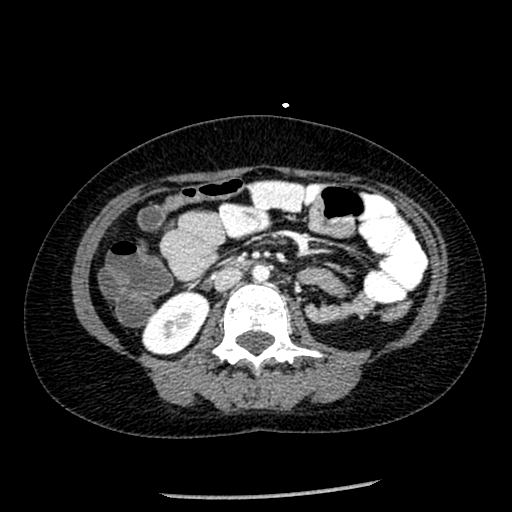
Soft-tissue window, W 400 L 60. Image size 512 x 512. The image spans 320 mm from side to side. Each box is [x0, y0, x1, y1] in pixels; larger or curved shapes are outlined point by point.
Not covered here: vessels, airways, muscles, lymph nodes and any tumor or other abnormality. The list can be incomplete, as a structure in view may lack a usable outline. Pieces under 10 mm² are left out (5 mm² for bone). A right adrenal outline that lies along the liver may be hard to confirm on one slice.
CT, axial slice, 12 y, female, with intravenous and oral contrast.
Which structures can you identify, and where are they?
The duodenum is at [200, 278, 211, 290]; outline 232,260 237,262 243,260 265,260 267,264 254,264 246,272 241,269 233,267 228,267 221,270 220,269 222,266. Small bowel: outline 260,180 301,184 333,182 389,200 410,221 427,257 420,282 398,301 379,303 364,314 326,324 313,323 305,313 307,302 320,307 338,300 317,287 298,281 295,276 298,269 305,266 327,268 355,295 362,288 366,274 376,268 379,254 358,233 340,239 314,232 308,226 306,206 298,213 271,207 267,211 271,224 268,227 225,241 201,277 186,281 177,278 159,248 160,230 189,210 213,209 225,201 248,205 252,199 247,185; [254, 239, 277, 245]. Large bowel at outline 135,236 147,239 149,253 166,265 173,276 173,285 153,303 154,311 144,324 133,329 122,325 116,319 100,292 96,272 104,263 106,251 112,242; outline 235,177 242,178 245,182 245,187 232,197 180,205 171,210 165,216 162,225 153,232 145,231 138,225 136,217 142,207 160,204 167,195 177,192 187,185 203,184; outline 409,299 413,300 414,304 403,317 390,323 380,322 378,319 378,313 381,309 386,306. Right kidney at outline 183,291 196,292 206,298 209,303 205,319 197,333 187,346 176,353 160,355 148,351 142,343 142,335 148,320 167,300. Bone at outline 265,283 273,285 272,289 285,303 286,316 289,317 290,341 299,348 314,350 321,354 320,356 297,355 291,362 287,360 280,362 272,356 261,361 256,368 246,358 231,364 213,352 224,337 224,312 232,294 246,285 261,286 with a hole 252,328 267,331 275,338 275,341 257,357 235,342 238,335. Body surface (skin) at outline 248,114 285,114 362,136 402,158 447,197 471,231 485,277 485,320 469,363 457,380 425,408 390,423 355,431 255,431 166,439 120,433 73,414 41,384 24,336 26,286 50,227 94,175 132,148 183,126.